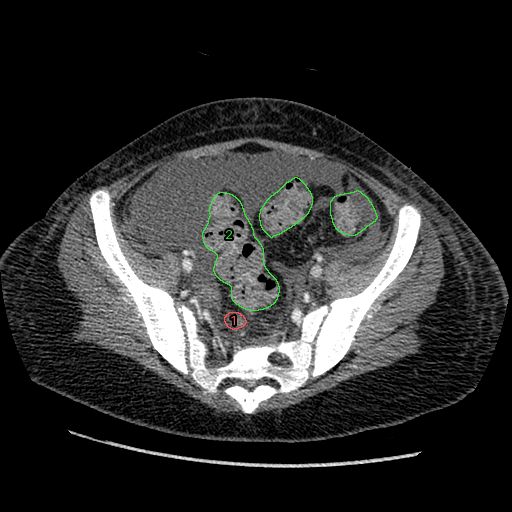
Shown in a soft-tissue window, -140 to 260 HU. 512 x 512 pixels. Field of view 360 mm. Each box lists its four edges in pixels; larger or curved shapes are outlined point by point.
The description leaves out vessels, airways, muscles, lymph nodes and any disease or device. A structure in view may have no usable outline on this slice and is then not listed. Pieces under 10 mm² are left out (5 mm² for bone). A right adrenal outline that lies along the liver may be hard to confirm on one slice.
Axial CT, female aged 12, IV contrast given.
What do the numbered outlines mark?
1: rectum
2: large bowel
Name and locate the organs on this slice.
Large bowel: outline (219, 192) (232, 194) (240, 201) (253, 234) (263, 248) (264, 265) (278, 283) (277, 299) (266, 308) (250, 310) (236, 304) (231, 298) (231, 287) (213, 271) (217, 255) (205, 246) (202, 232) (208, 222) (211, 201); left=259, top=177, right=312, bottom=237; left=330, top=190, right=377, bottom=235. Rectum at left=224, top=312, right=246, bottom=329. Bone: outline (99, 191) (106, 192) (109, 197) (111, 224) (119, 248) (133, 272) (145, 284) (163, 290) (172, 299) (184, 332) (183, 355) (187, 373) (175, 367) (153, 346) (136, 303) (101, 253) (90, 205) (91, 197); outline (405, 206) (412, 207) (420, 218) (411, 255) (403, 269) (372, 302) (349, 348) (334, 365) (316, 376) (312, 374) (316, 341) (328, 315) (325, 314) (313, 339) (306, 342) (311, 347) (306, 368) (308, 376) (295, 389) (282, 391) (282, 385) (268, 375) (257, 378) (227, 375) (218, 382) (214, 391) (210, 391) (194, 378) (188, 331) (178, 308) (183, 306) (192, 313) (196, 322) (196, 338) (204, 348) (203, 366) (210, 375) (217, 375) (219, 368) (230, 364) (241, 350) (262, 347) (272, 349) (266, 358) (270, 365) (290, 372) (294, 364) (279, 348) (282, 343) (301, 344) (302, 325) (309, 313) (323, 306) (329, 312) (332, 302) (361, 293) (374, 280) (392, 250) (399, 213); outline (234, 386) (239, 386) (248, 392) (253, 392) (259, 386) (268, 386) (273, 388) (275, 392) (268, 398) (260, 401) (251, 412) (246, 412) (244, 411) (241, 404) (226, 392) (228, 388). Body surface (skin) at outline (244, 97) (278, 98) (306, 104) (358, 130) (425, 181) (485, 247) (505, 282) (507, 304) (487, 363) (474, 387) (461, 400) (400, 425) (346, 437) (306, 443) (244, 443) (180, 437) (133, 425) (50, 391) (32, 378) (16, 344) (1, 295) (1, 251) (38, 220) (76, 179) (129, 142) (194, 106).